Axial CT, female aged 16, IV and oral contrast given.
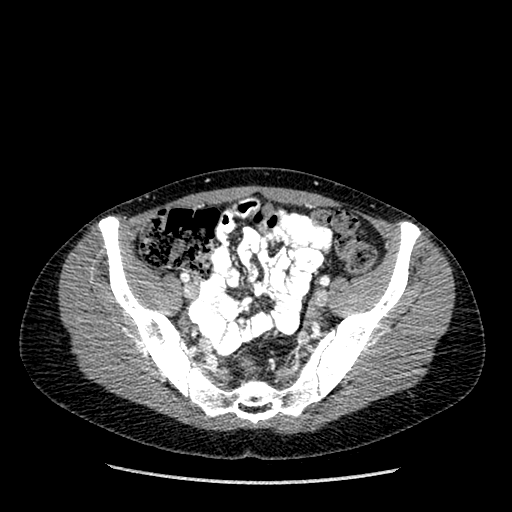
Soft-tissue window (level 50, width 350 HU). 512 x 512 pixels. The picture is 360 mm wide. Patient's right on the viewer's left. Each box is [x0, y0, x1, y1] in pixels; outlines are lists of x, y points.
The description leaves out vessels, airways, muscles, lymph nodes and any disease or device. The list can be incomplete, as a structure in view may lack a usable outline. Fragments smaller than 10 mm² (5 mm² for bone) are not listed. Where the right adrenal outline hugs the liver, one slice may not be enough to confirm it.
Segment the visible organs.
Small bowel: outline 249,196 305,215 317,226 329,229 331,246 323,251 325,258 313,272 309,290 302,299 297,328 292,334 272,328 245,342 229,355 221,355 191,320 188,311 199,296 200,285 213,275 212,259 218,247 217,232 222,214 231,204. Large bowel: outline 196,206 216,207 221,210 215,230 217,242 209,258 212,265 209,278 203,280 189,271 161,269 148,265 138,251 138,237 146,221 163,208; [239, 356, 257, 375]; outline 317,208 336,208 348,212 357,218 361,229 377,253 374,263 368,269 358,274 351,274 345,270 344,265 336,254 334,232 330,228 315,221 309,214. Bone: outline 109,216 119,223 118,245 132,294 145,308 165,313 185,346 182,351 189,364 224,392 232,392 251,381 262,382 277,391 292,386 322,340 349,314 370,310 384,294 399,251 400,225 409,222 420,233 411,250 403,293 379,325 372,329 347,373 323,397 306,405 298,415 280,411 254,423 229,411 207,415 188,394 173,384 145,349 137,326 118,303 110,287 108,256 99,227 100,221 with a hole 239,402 245,405 271,402 272,409 249,414 238,408. Body surface (skin): outline 246,166 299,170 359,190 409,214 449,249 475,297 485,340 482,370 472,389 462,399 400,433 340,453 303,459 211,459 163,451 111,433 63,409 38,388 20,353 20,326 32,286 50,257 85,224 113,206 188,176.